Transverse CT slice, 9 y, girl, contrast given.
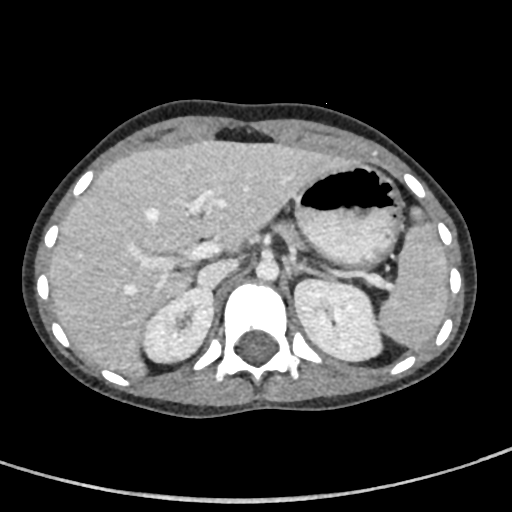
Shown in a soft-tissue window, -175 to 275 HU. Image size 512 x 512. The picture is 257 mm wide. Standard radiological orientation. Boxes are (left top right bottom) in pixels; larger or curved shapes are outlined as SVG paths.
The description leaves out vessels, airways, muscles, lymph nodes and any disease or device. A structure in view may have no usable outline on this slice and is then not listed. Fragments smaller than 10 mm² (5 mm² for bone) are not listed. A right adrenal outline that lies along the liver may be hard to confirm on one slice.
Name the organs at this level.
Liver, right kidney, spinal canal, pancreas, left adrenal gland, stomach, left kidney and spleen.
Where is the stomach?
Outline M358 164L376 168L395 184L403 210L401 232L392 252L380 263L361 268L339 265L316 252L302 235L293 209L294 195L312 181L332 170Z.
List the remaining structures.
Liver: outline M203 140L282 144L352 158L357 162L326 171L299 188L272 218L249 233L236 250L222 248L213 240L201 237L171 253L140 256L138 262L142 267L163 277L193 268L195 271L189 286L158 308L143 324L139 350L145 371L139 376L110 371L85 357L72 345L54 309L49 271L64 219L100 173L119 158L139 151L172 148Z
Right kidney: outline M196 287L207 288L213 294L211 322L201 345L194 353L179 361L157 363L151 360L142 343L147 321L169 302Z
Spinal canal: outline M253 331H260L268 334L275 340L277 344L276 350L272 357L261 365H254L245 361L237 354L235 349L236 341L243 335Z
Pancreas: outline M284 221L290 222L296 228L302 239L308 246V250H302L298 248L275 230L276 224Z
Left adrenal gland: (291 261 337 281)
Left kidney: outline M308 279L350 284L366 294L382 342L376 355L360 361L340 359L324 352L309 338L298 317L294 299L298 282Z
Spleen: outline M412 206L422 209L435 225L448 264V297L443 318L432 337L416 347L394 341L377 324L378 312L398 279L397 261L406 231L412 225Z
Skeleton: (37 275 48 299); (44 225 58 247); (52 323 68 346); (73 171 92 195); (102 370 128 385); (194 339 221 369); outline M239 286L269 287L277 293L285 310L284 336L290 353L293 356L295 354L292 345L298 332L321 360L314 362L298 356L296 378L288 367L282 372L276 369L264 370L258 379L244 369L232 374L225 373L218 380L216 374L224 358L225 349L226 304L232 292Z with a hole M251 328L266 331L280 346L279 351L259 368L247 364L232 348L237 339Z; (391 356 414 374); (404 174 425 197); (436 319 452 345); (438 223 451 244); (450 268 460 293)
Outer skin contour: outline M178 100L321 106L371 126L420 164L460 212L475 258L473 310L465 333L450 358L420 381L362 403L324 410L259 409L217 417H181L137 407L103 395L67 372L40 339L24 302L22 265L31 230L55 188L107 134L141 112Z